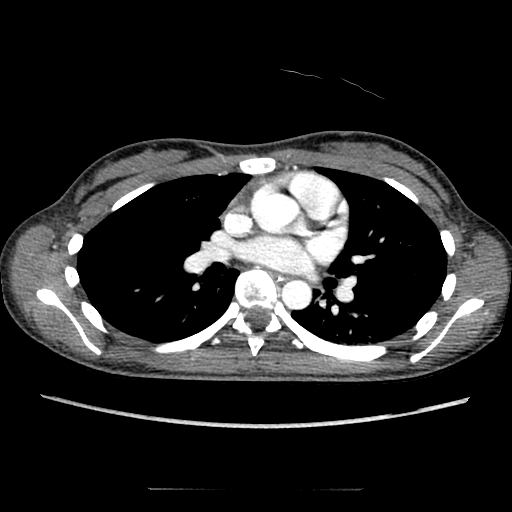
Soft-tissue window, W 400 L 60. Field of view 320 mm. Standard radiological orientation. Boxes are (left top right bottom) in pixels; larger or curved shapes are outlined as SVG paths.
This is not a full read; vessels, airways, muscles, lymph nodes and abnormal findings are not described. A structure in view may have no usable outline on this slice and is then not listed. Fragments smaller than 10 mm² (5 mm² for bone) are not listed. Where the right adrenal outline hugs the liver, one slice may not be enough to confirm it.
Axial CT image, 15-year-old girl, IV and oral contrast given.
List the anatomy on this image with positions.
Right breast: outline M168 139L193 142L201 146L206 154L127 176L101 189L77 210H74L76 188L84 173L97 160L125 146Z
Right lung: outline M229 171L248 174L250 179L227 207L221 218V227L185 262V267L195 273L216 261L238 270L234 295L226 310L200 331L174 341L151 343L113 329L80 288L75 259L85 233L104 215L159 182L193 173Z
Heart: outline M291 170L311 171L324 176L341 192L348 207L349 231L344 245L323 270L314 273L284 272L240 260L234 254L235 242L252 238L258 232V224L250 208V196L256 186Z
Spinal canal: (245 306 269 330)
Esophagus: (272 273 290 285)
Left lung: outline M324 169L365 176L390 186L410 200L439 234L445 252V276L439 293L412 325L398 333L375 336L361 334L349 326L345 335L338 332L329 335L308 329L293 317L294 312L316 305L323 310L328 308L332 316L344 310L355 319L368 317L365 312L349 308L355 299L356 271L344 277L331 271L350 234V204L337 183L323 173Z with a hole M354 253L377 255L365 264L355 266L349 261Z
Left breast: outline M348 131L384 135L399 140L420 152L444 175L452 191L453 206L451 208L412 174L389 163L367 157L307 148L324 136Z
Skeleton: outline M43 288L52 291L57 296L81 327L88 340L98 349L99 351L97 353L85 344L76 326L64 311L54 305L43 302L37 296V292Z; (65 267 78 286); (68 234 82 253); outline M84 302L92 306L97 311L104 328L102 330L97 328L85 316L82 311V304Z; outline M147 184L149 185V187L144 191L119 207L115 209L113 207L114 204L121 197Z; outline M256 269L267 273L275 285L277 300L291 318L310 333L343 346H381L384 352L369 361H355L320 353L305 345L299 347L294 343L297 336L281 319L278 329L274 331L266 329L273 310L257 304L239 307L243 320L250 330L248 334L235 328L234 319L231 318L193 349L167 352L158 350L160 346L192 336L218 320L230 305L237 301L238 277L244 272Z; (240 158 275 173); (248 337 263 354); outline M388 178L395 180L408 188L415 195L416 200L411 199L388 183L386 180Z; outline M472 298H477L481 300L483 302L482 305L470 313L454 319L450 323L441 339L419 359L416 361H412V356L425 350L448 325L459 307L467 300Z; outline M429 312L435 313V322L424 334L417 338L415 337L417 333L416 325L420 319Z; (441 230 454 254); (442 274 455 299)
Outer skin contour: outline M327 130L374 132L416 149L439 168L469 208L510 240V298L497 334L471 358L433 375L391 383L293 385L128 379L97 373L58 357L17 324L2 300L1 244L26 219L58 199L82 172L107 153L128 144L159 138L259 144Z